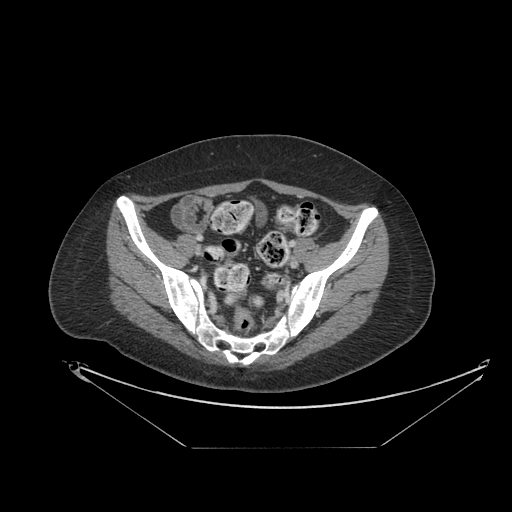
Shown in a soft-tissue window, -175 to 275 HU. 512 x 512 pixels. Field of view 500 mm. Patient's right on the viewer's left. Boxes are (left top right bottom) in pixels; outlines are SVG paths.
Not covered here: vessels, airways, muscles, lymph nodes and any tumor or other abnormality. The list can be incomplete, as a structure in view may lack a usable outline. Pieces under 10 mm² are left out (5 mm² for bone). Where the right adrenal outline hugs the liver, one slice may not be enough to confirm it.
Transverse CT slice, 16-year-old girl, IV and oral contrast given.
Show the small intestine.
At (169 194 213 234); outline M247 195H254L258 197L267 206L268 220L267 223L261 229H258L254 224V208L252 202L246 197Z.
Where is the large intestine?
Outline M227 237L235 238L240 242V248L232 259L235 262L245 263L251 271V282L241 305L248 306V295L251 293L258 294L263 298V306L251 314L254 322L253 327L246 333H239L234 329L235 309L232 305L223 303L224 294L213 283L215 265L207 262L201 255L204 247L210 244L217 245L222 238Z; (208 200 253 235); (255 230 289 267); (260 271 288 289); (275 200 321 237).
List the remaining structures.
Bones: outline M121 196L133 204L141 232L152 253L164 265L182 271L189 280L193 279L201 286L203 307L209 321L226 334L243 339L270 332L284 316L285 329L289 332L288 311L294 287H298L308 274L325 269L339 257L365 209L375 208L377 214L367 225L351 259L328 276L311 319L274 353H261L244 364L240 361L250 351H231L238 360L230 362L224 353L230 349L229 342L216 339L217 349L210 351L199 340L198 334L189 330L176 315L169 303L160 269L139 249L129 233L117 204Z with a hole M260 342L266 347L260 353L254 352L253 347Z
Skin surface: outline M237 134H285L319 142L362 163L402 194L419 224L435 272L429 315L410 340L378 361L322 385L282 393H249L231 388L213 389L175 379L125 356L103 341L79 339L58 326L48 299L50 273L64 236L91 196L111 177L151 158L193 142Z